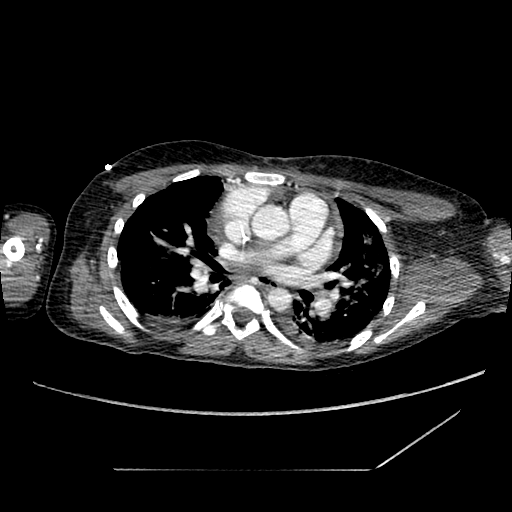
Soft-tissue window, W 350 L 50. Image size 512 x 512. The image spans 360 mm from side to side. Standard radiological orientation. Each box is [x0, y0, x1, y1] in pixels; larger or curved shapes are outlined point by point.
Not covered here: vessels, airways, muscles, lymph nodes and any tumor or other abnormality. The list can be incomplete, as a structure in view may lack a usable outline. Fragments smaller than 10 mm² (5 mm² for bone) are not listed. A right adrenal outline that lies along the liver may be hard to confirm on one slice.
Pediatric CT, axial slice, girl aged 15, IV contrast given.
Anatomy:
[{"structure": "right lung", "location": ["outline 201,175 217,176 223,184 223,190 206,219 206,231 213,242 214,252 208,261 201,259 195,254 191,235 180,252 190,265 191,290 197,295 213,294 214,298 200,315 142,313 122,286 117,252 120,234 129,217 148,196 174,182"]},
{"structure": "right breast", "location": ["outline 167,141 186,141 191,144 191,147 180,152 158,153 151,150 153,146"]},
{"structure": "heart", "location": ["outline 243,185 293,186 328,196 342,223 340,248 332,263 314,273 278,275 249,269 227,257 211,235 209,219 220,196"]},
{"structure": "spinal canal", "location": ["[233, 309, 250, 321]"]},
{"structure": "esophagus", "location": ["outline 257,273 262,273 271,277 278,283 279,286 273,289 259,283 255,278 255,274"]},
{"structure": "left lung", "location": ["outline 338,199 361,210 376,227 387,253 389,285 380,309 364,327 348,336 320,341 304,326 310,329 313,320 327,320 338,302 347,296 343,290 355,285 353,280 343,274 342,267 338,270 331,267 339,257 344,236"]},
{"structure": "skeleton", "location": ["outline 12,237 18,237 21,240 21,242 24,245 24,253 18,260 12,261 8,265 8,258 3,252 3,245", "outline 100,306 102,306 119,323 123,328 121,332 117,331 106,321 100,312", "[107, 247, 117, 267]", "[114, 219, 123, 233]", "outline 115,287 125,296 135,310 135,319 140,326 133,323 118,304 114,294", "[133, 194, 144, 207]", "[174, 170, 198, 181]", "outline 216,301 220,302 223,307 226,304 232,307 230,313 234,323 234,328 236,330 243,331 246,328 246,326 254,319 257,321 259,326 258,328 255,331 238,339 230,329 225,324 222,323 225,313 222,309 221,313 208,324 213,327 213,333 205,333 203,327 195,329 196,324 214,306", "outline 244,285 251,286 259,294 259,298 263,306 263,309 269,311 269,318 274,327 296,347 292,347 285,343 272,333 266,327 261,313 255,312 250,308 239,304 237,301 233,299 231,300 230,296 233,294 234,291 237,288", "outline 249,172 277,174 283,177 283,181 281,183 276,184 254,183 246,178 246,174", "outline 365,331 371,332 370,336 361,345 353,349 349,349 353,338", "[366, 208, 386, 231]", "outline 420,301 422,301 425,306 422,313 410,320 405,321 396,327 381,341 377,343 374,340 378,336 391,330", "[383, 297, 393, 314]", "[390, 257, 399, 277]", "[502, 256, 508, 261]"]},
{"structure": "outer skin contour", "location": ["outline 181,140 212,142 260,156 340,155 364,158 454,188 472,198 489,214 510,222 509,298 495,313 460,321 386,357 341,369 308,372 286,368 240,369 197,360 127,353 67,335 43,313 23,319 13,318 1,296 0,281 1,217 6,209 14,204 30,204 44,210 60,224 81,192 103,169 108,171 112,163 141,148"]}]